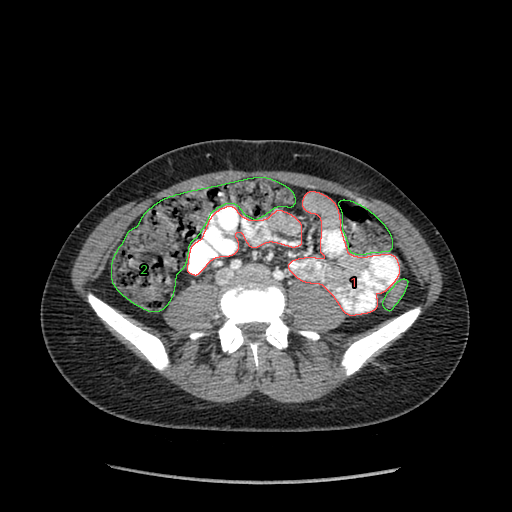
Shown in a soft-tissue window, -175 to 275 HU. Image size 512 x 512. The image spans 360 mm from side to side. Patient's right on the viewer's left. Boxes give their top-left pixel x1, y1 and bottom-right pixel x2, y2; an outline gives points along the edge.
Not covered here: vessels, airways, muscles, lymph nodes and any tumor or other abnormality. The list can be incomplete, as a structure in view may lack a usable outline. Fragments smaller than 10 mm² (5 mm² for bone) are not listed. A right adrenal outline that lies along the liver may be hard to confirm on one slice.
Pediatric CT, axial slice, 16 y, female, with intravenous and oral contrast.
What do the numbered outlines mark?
1: small bowel
2: large bowel
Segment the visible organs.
Large bowel: outline [253, 177, 270, 178, 288, 187, 295, 197, 293, 206, 275, 207, 257, 219, 245, 215, 233, 203, 214, 210, 190, 243, 185, 265, 176, 275, 173, 295, 159, 311, 143, 309, 116, 289, 111, 279, 114, 254, 127, 232, 138, 224, 149, 208, 175, 194]; x1=338 y1=199 x2=392 y2=254; outline [403, 278, 408, 281, 405, 291, 398, 302, 389, 311, 383, 307, 382, 301, 386, 293, 394, 284]; area 61.2 cm²
Small bowel: outline [226, 206, 234, 207, 249, 220, 265, 219, 276, 210, 291, 214, 301, 224, 301, 244, 291, 247, 270, 241, 251, 247, 243, 235, 237, 232, 235, 236, 238, 249, 234, 254, 214, 258, 196, 275, 189, 273, 187, 264, 191, 246, 202, 237, 211, 216]; outline [309, 191, 319, 192, 335, 203, 340, 229, 350, 254, 358, 257, 391, 254, 397, 259, 399, 274, 385, 291, 376, 294, 377, 306, 374, 310, 349, 315, 321, 284, 302, 281, 289, 270, 288, 264, 292, 260, 324, 257, 320, 252, 320, 218, 302, 206, 303, 197]; area 48.8 cm²
Bone: outline [90, 295, 109, 306, 139, 328, 155, 336, 162, 343, 167, 356, 167, 364, 161, 369, 155, 367, 129, 340, 124, 338, 97, 314, 89, 302, 88, 297]; x1=191 y1=332 x2=200 y2=339; outline [271, 286, 275, 286, 283, 294, 285, 304, 280, 319, 287, 328, 287, 344, 282, 348, 277, 348, 266, 338, 268, 324, 252, 321, 241, 323, 238, 326, 243, 336, 241, 345, 230, 353, 225, 351, 220, 340, 220, 330, 228, 319, 221, 310, 220, 300, 222, 296, 233, 288, 252, 290, 255, 288, 265, 289]; x1=251 y1=344 x2=257 y2=362; x1=303 y1=331 x2=319 y2=340; outline [417, 308, 419, 309, 419, 313, 405, 330, 379, 348, 354, 372, 348, 375, 346, 373, 346, 368, 342, 365, 342, 361, 346, 351, 354, 342, 377, 331, 387, 323, 406, 312]
Body surface (skin): outline [230, 139, 293, 140, 348, 154, 393, 183, 436, 228, 455, 261, 463, 283, 469, 329, 457, 366, 430, 398, 407, 413, 382, 423, 333, 431, 172, 429, 141, 425, 111, 415, 84, 399, 62, 376, 44, 343, 40, 307, 52, 266, 70, 233, 107, 193, 150, 160, 189, 144]